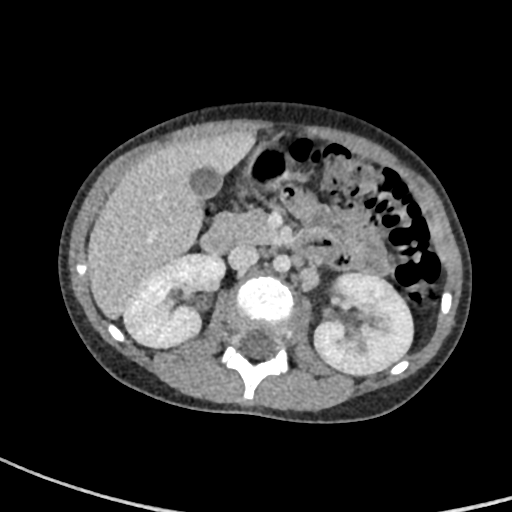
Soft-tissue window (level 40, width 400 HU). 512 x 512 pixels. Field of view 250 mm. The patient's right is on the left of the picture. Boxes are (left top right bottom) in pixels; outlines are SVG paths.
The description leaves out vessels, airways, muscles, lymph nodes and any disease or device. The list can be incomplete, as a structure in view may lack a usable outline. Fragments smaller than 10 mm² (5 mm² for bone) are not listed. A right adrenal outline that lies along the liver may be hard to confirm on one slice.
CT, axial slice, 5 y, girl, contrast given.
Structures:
[{"structure": "spinal canal", "location": ["(242 327 274 356)"]},
{"structure": "liver", "location": ["outline M246 131L254 132L255 140L228 171L223 173L210 162H199L186 172V189L201 204L203 211L195 239L185 251L144 274L129 292L119 315L108 317L94 297L88 249L96 220L116 185L134 166L161 150L201 138Z"]},
{"structure": "gallbladder", "location": ["(187 164 222 198)"]},
{"structure": "stomach", "location": ["(245 142 289 190)"]},
{"structure": "pancreas", "location": ["(213 208 277 244)"]},
{"structure": "duodenum", "location": ["(200 228 230 254)", "(277 235 303 250)"]},
{"structure": "small intestine", "location": ["outline M286 183L308 188L322 202L341 196L375 214L385 245L394 257L388 273L378 275L360 270H336L320 259L302 254L305 244L302 224L283 207L277 197L279 188Z"]},
{"structure": "large intestine", "location": ["(202 201 216 230)", "outline M299 136H307L317 145L337 142L348 148L359 161L375 168L391 166L400 173L423 209L431 229L433 248L441 261V273L435 283L437 305L434 308L417 309L394 281L391 271L398 256L384 238L379 216L342 193L328 195L323 192L322 166L319 163H296L290 157L288 146Z"]},
{"structure": "right kidney", "location": ["outline M189 254H209L219 258L225 266L223 275L214 284L208 287L184 283L175 285L165 299L164 302L171 311L181 306L193 308L200 316L199 330L185 341L168 347H153L139 342L130 334L123 320L130 294L147 274Z"]},
{"structure": "left kidney", "location": ["outline M350 273L370 274L385 281L402 298L411 315L412 338L406 352L389 366L373 373L348 374L339 371L326 363L314 346L316 328L324 322L337 321L342 324L347 340L356 341L361 351L367 350L359 326L367 324L375 327L381 318L348 303L331 289L337 278Z"]},
{"structure": "bones", "location": ["(109 325 123 340)", "outline M229 347H232L254 367L263 362L269 361L274 358L281 350H283L286 355L287 368L285 371H281L278 374H269L264 377L253 390V396L250 399L246 398L244 397L245 384L239 372L236 369L228 367L227 363L222 360L226 350Z", "(238 277 292 320)", "(391 361 407 374)", "(442 293 451 313)"]},
{"structure": "skin surface", "location": ["outline M245 100L307 102L341 110L370 122L397 138L423 160L443 186L457 214L471 262V297L465 325L452 352L433 377L406 402L383 415L342 423H305L199 411L160 401L128 387L109 374L90 353L68 314L58 275L60 236L70 205L89 173L116 147L152 126L206 106Z"]}]